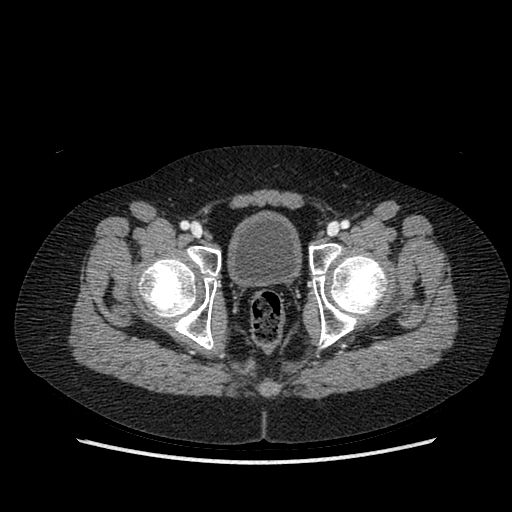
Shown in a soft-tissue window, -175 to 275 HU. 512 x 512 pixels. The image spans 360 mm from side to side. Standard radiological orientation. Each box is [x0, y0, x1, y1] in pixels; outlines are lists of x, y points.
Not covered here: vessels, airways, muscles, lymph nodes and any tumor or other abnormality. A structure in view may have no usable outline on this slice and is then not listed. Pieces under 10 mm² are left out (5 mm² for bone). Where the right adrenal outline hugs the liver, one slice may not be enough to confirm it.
CT, axial slice, 13 y, boy, with intravenous and oral contrast.
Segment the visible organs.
[{"structure": "urinary bladder", "location": ["outline 263,209 285,215 294,225 301,245 301,270 298,277 288,283 240,285 231,278 227,268 230,238 244,218"]},
{"structure": "rectum", "location": ["[250, 289, 284, 350]"]},
{"structure": "right femoral head", "location": ["outline 168,259 183,263 193,274 195,281 195,299 193,303 186,310 174,316 162,316 154,312 142,298 138,289 139,280 146,269 159,260"]},
{"structure": "left femoral head", "location": ["[331, 256, 386, 313]"]},
{"structure": "other bones", "location": ["outline 195,246 203,246 217,250 221,260 219,269 213,277 217,285 209,317 209,327 213,341 213,344 209,348 204,347 190,337 179,332 176,328 177,323 183,316 196,310 204,302 206,296 206,285 204,280 211,276 208,271 202,271 188,253 188,250", "outline 323,244 336,244 340,248 339,252 329,263 323,274 323,291 325,297 335,308 342,312 345,310 347,311 355,319 352,329 325,346 320,339 322,319 314,291 314,279 316,276 310,266 310,247"]},
{"structure": "skin surface", "location": ["outline 252,144 307,146 334,152 393,180 443,198 480,228 510,277 510,294 491,354 474,381 416,417 363,435 301,445 268,442 204,445 165,439 115,423 65,396 26,364 14,333 20,288 40,246 72,209 97,194 145,178 184,156 212,148"]}]